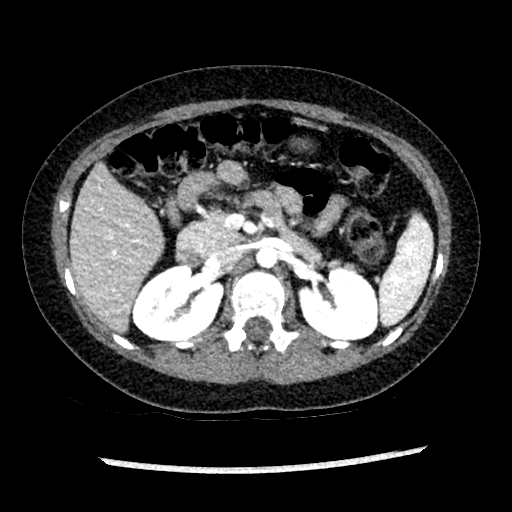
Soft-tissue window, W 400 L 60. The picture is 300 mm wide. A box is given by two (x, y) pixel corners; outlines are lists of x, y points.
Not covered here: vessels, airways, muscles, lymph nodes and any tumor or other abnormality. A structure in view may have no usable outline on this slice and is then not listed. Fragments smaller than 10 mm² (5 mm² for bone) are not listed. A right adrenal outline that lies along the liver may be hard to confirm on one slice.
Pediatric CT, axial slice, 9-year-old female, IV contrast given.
Anatomy:
| Organ or tissue | Where |
|---|---|
| Vertebral canal | outline (256, 316) (265, 317) (270, 322) (270, 331) (268, 335) (264, 338) (252, 338) (246, 333) (244, 329) (245, 322) (249, 318) |
| Liver | outline (101, 160) (127, 190) (150, 208) (163, 233) (162, 251) (135, 294) (124, 332) (110, 328) (93, 313) (80, 292) (71, 262) (71, 231) (78, 196) (90, 171) |
| Spleen | outline (413, 210) (421, 213) (432, 233) (433, 249) (429, 271) (423, 289) (412, 307) (398, 322) (386, 326) (380, 320) (379, 283) (392, 262) (398, 240) |
| Stomach | outline (295, 136) (308, 136) (312, 138) (316, 143) (316, 148) (313, 151) (307, 152) (295, 152) (291, 150) (288, 146) (288, 142) (291, 138) |
| Pancreas | outline (211, 204) (217, 204) (225, 211) (231, 212) (224, 220) (224, 226) (229, 230) (240, 233) (245, 239) (239, 243) (227, 245) (205, 258) (203, 258) (200, 252) (193, 247) (177, 249) (175, 243) (180, 231) (189, 223) (205, 218) (208, 214) (207, 207); outline (275, 213) (280, 213) (284, 224) (310, 242) (325, 260) (340, 259) (344, 262) (354, 263) (361, 268) (361, 271) (357, 273) (340, 266) (317, 267) (305, 260) (279, 236) (274, 224) (270, 219) (270, 216) |
| Duodenum | outline (184, 249) (194, 249) (199, 253) (200, 262) (197, 266) (189, 267) (179, 263) (176, 260) (176, 252) |
| Small bowel | outline (224, 160) (233, 160) (244, 167) (248, 173) (249, 184) (246, 187) (240, 187) (232, 183) (225, 183) (220, 190) (203, 194) (198, 198) (192, 211) (180, 211) (182, 218) (181, 225) (176, 229) (171, 228) (166, 215) (167, 195) (185, 177) (202, 170) (213, 171); outline (295, 166) (317, 168) (324, 173) (333, 190) (346, 195) (351, 201) (351, 204) (343, 209) (331, 231) (323, 238) (312, 236) (283, 211) (275, 211) (264, 216) (262, 210) (255, 205) (239, 207) (234, 203) (235, 193) (265, 189) (274, 173) |
| Large bowel | outline (219, 113) (233, 114) (240, 121) (250, 116) (260, 120) (283, 116) (293, 124) (293, 131) (280, 143) (264, 146) (253, 153) (241, 150) (225, 153) (213, 148) (201, 168) (174, 176) (159, 173) (128, 178) (108, 164) (109, 154) (123, 139) (136, 132) (149, 132) (168, 122) (186, 125); outline (354, 133) (370, 140) (388, 154) (391, 160) (389, 178) (384, 189) (377, 196) (365, 196) (361, 194) (350, 174) (337, 159) (335, 150) (337, 140) (345, 134); outline (357, 207) (365, 207) (382, 225) (381, 233) (385, 241) (386, 250) (381, 261) (372, 266) (366, 264) (355, 253) (354, 246) (346, 233) (346, 223) (348, 217) (352, 210) |
| Right kidney | outline (177, 266) (189, 268) (191, 273) (188, 296) (174, 310) (175, 316) (187, 313) (191, 301) (216, 282) (223, 286) (221, 300) (210, 324) (194, 336) (185, 340) (156, 339) (135, 324) (133, 306) (148, 281) |
| Left kidney | outline (335, 269) (347, 270) (361, 276) (373, 289) (377, 303) (377, 322) (374, 330) (365, 337) (353, 340) (328, 337) (314, 329) (303, 315) (298, 297) (298, 290) (302, 287) (314, 291) (323, 301) (333, 306) (336, 304) (330, 292) (329, 278) (330, 272) |
| Bone | (60, 201)-(68, 211); (65, 269)-(75, 293); (113, 334)-(133, 349); (176, 341)-(193, 348); outline (252, 272) (272, 275) (278, 279) (283, 288) (281, 327) (286, 332) (296, 332) (298, 335) (290, 341) (282, 352) (276, 349) (269, 338) (273, 330) (272, 324) (266, 317) (257, 314) (244, 322) (242, 329) (246, 336) (241, 342) (240, 348) (232, 351) (228, 346) (224, 334) (234, 324) (235, 311) (231, 299) (232, 292) (237, 279) (239, 280); (331, 340)-(348, 348); (382, 328)-(401, 345); (435, 254)-(443, 276) |
| Body surface (skin) | outline (236, 64) (312, 68) (365, 84) (396, 101) (423, 122) (450, 151) (467, 179) (475, 200) (480, 236) (477, 274) (469, 300) (454, 327) (435, 350) (400, 381) (374, 397) (342, 407) (298, 412) (209, 415) (153, 407) (119, 390) (90, 369) (53, 331) (32, 295) (22, 253) (22, 220) (32, 183) (53, 149) (97, 109) (137, 86) (185, 70) |